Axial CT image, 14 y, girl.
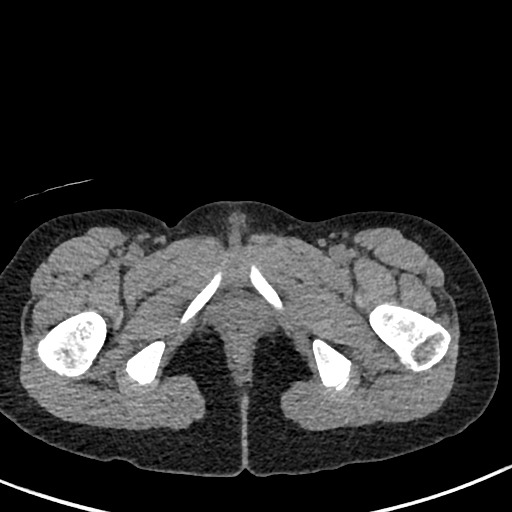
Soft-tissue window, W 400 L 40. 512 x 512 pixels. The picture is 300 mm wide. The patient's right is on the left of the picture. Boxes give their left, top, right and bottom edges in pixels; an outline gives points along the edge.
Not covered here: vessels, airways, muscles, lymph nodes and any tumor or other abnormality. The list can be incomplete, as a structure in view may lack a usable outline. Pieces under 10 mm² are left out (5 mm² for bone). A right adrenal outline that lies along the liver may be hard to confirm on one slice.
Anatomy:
| Label | Position |
|---|---|
| Right proximal femur | outline (86, 311) (94, 312) (103, 318) (106, 324) (105, 339) (84, 372) (75, 376) (61, 375) (52, 370) (40, 358) (37, 353) (37, 346) (56, 326) (68, 318) |
| Left proximal femur | outline (381, 304) (417, 312) (441, 325) (450, 335) (449, 344) (443, 357) (426, 369) (409, 369) (370, 325) (371, 312) |
| Other bones | left=126, top=341, right=164, bottom=384; outline (217, 274) (220, 275) (220, 279) (214, 292) (191, 317) (183, 322) (181, 320) (190, 304); outline (253, 266) (277, 294) (281, 303) (280, 307) (277, 307) (268, 301) (253, 284) (250, 277); left=313, top=340, right=350, bottom=390 |
| Skin surface | outline (228, 200) (262, 202) (305, 220) (323, 220) (363, 211) (399, 212) (423, 218) (442, 229) (474, 265) (493, 308) (499, 342) (499, 374) (495, 391) (483, 412) (457, 434) (392, 459) (301, 475) (244, 473) (230, 477) (161, 473) (119, 461) (81, 457) (32, 437) (1, 416) (0, 272) (33, 230) (58, 216) (107, 208) (134, 210) (174, 222) (200, 206) |